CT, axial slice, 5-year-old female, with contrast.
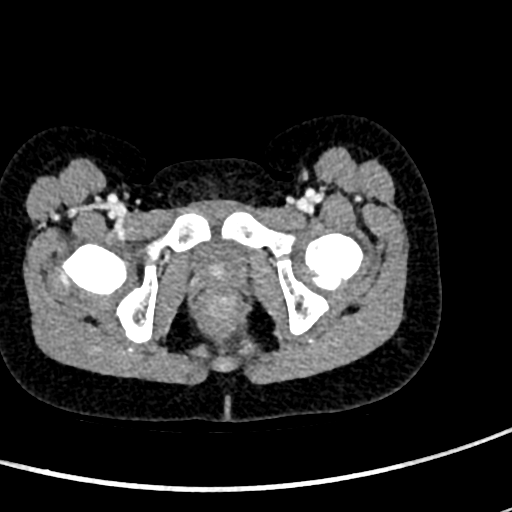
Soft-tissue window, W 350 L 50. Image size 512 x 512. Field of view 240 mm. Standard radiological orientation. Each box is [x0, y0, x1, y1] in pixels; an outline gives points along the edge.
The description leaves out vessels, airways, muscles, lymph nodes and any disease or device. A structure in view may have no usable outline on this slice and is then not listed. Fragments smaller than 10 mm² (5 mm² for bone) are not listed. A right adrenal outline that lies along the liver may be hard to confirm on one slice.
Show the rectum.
At [193, 287, 244, 340].
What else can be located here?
Right proximal femur: outline 83,244 96,244 116,254 123,260 127,277 113,293 100,294 90,292 79,287 71,279 68,281 70,286 68,288 62,283 60,278 62,264
Urinary bladder: [194, 240, 243, 263]
Left proximal femur: outline 332,232 345,234 354,240 361,248 362,260 358,270 351,277 337,288 329,290 318,285 309,275 305,253 312,241
Other bones: [117, 266, 157, 342]; outline 185,214 196,214 202,217 208,225 209,237 182,251 177,251 169,245 165,245 159,250 155,257 152,257 149,251 150,247 162,239 170,230 175,221 180,216; outline 236,212 244,212 266,228 290,236 293,240 289,251 279,256 266,245 251,247 233,238 225,237 222,234 224,222 229,216; outline 283,259 290,262 294,277 310,291 322,297 327,304 325,311 305,331 299,334 293,333 290,329 288,307 280,284 278,262
Skin surface: outline 332,113 364,116 390,131 417,166 433,206 441,272 441,317 429,355 403,387 375,403 333,414 254,423 146,423 91,417 51,406 27,392 1,365 1,166 28,138 54,126 84,126 126,140 151,166 163,167 206,158 253,158 284,129 303,120